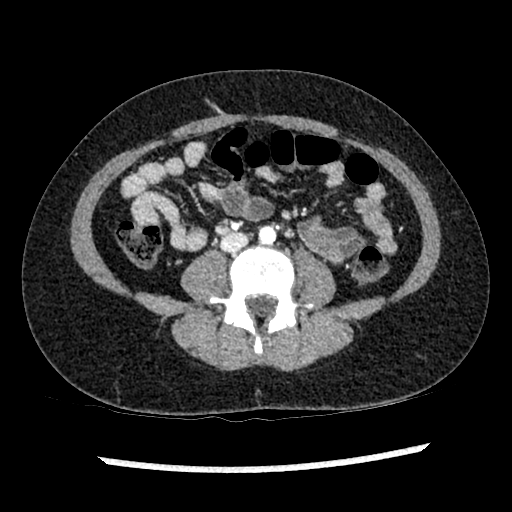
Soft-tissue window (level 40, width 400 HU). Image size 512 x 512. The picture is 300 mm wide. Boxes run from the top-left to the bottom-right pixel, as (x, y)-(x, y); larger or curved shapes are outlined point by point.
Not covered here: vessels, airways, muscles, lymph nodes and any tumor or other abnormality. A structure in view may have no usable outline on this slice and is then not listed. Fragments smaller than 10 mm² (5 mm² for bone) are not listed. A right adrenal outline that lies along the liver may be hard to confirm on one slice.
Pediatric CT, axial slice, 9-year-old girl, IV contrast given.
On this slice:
- Small intestine: outline (237, 125) (248, 131) (239, 151) (245, 189) (272, 204) (274, 212) (270, 216) (253, 222) (230, 215) (218, 204) (207, 201) (198, 189) (199, 183) (219, 188) (226, 186) (231, 179) (205, 153) (196, 165) (186, 166) (178, 174) (166, 175) (151, 186) (177, 206) (179, 220) (186, 231) (201, 228) (205, 232) (207, 240) (201, 249) (175, 248) (170, 240) (170, 226) (159, 210) (159, 223) (140, 224) (136, 220) (130, 210) (134, 198) (120, 192) (120, 183) (125, 177) (149, 161) (164, 163) (171, 158) (181, 159) (187, 143) (204, 140) (211, 145); (256, 166)-(281, 183); outline (278, 128) (334, 138) (341, 146) (339, 157) (342, 160) (348, 154) (360, 151) (377, 161) (379, 179) (387, 191) (382, 200) (383, 213) (392, 228) (396, 245) (393, 254) (383, 252) (376, 243) (374, 232) (354, 210) (355, 199) (366, 198) (368, 195) (364, 187) (347, 179) (338, 186) (329, 187) (326, 184) (327, 176) (316, 167) (286, 171) (274, 162) (269, 136); outline (313, 216) (318, 216) (326, 228) (336, 228) (345, 225) (351, 226) (365, 241) (355, 252) (341, 263) (330, 262) (311, 250) (298, 234) (296, 228) (297, 222); about 51.9 cm² on this slice
- Large intestine: outline (128, 218) (139, 226) (156, 225) (162, 231) (163, 247) (155, 256) (155, 264) (150, 268) (142, 268) (136, 265) (124, 252) (116, 239) (116, 224) (120, 220); outline (255, 138) (262, 139) (267, 145) (269, 149) (269, 159) (259, 167) (250, 168) (244, 159) (243, 150) (246, 144); outline (369, 244) (377, 247) (380, 250) (389, 265) (389, 270) (383, 276) (375, 281) (360, 282) (357, 281) (352, 275) (352, 265) (359, 251) (364, 246); about 11.9 cm² on this slice
- Skeleton: outline (257, 248) (280, 252) (292, 266) (293, 282) (289, 294) (291, 301) (296, 305) (295, 323) (292, 326) (272, 332) (268, 330) (278, 304) (278, 299) (268, 293) (257, 293) (254, 296) (249, 294) (244, 298) (246, 312) (253, 322) (254, 333) (235, 326) (232, 322) (226, 323) (224, 321) (226, 305) (223, 302) (210, 301) (212, 297) (227, 299) (231, 295) (233, 288) (230, 269) (234, 260) (245, 250); (254, 336)-(262, 353)
- Outer skin contour: outline (262, 69) (311, 72) (351, 84) (395, 111) (437, 155) (473, 212) (487, 256) (489, 295) (483, 324) (475, 342) (460, 363) (426, 391) (404, 401) (356, 411) (273, 410) (154, 417) (113, 407) (87, 396) (70, 384) (45, 357) (32, 334) (24, 308) (24, 247) (44, 191) (78, 143) (107, 114) (133, 96) (159, 84) (195, 74)